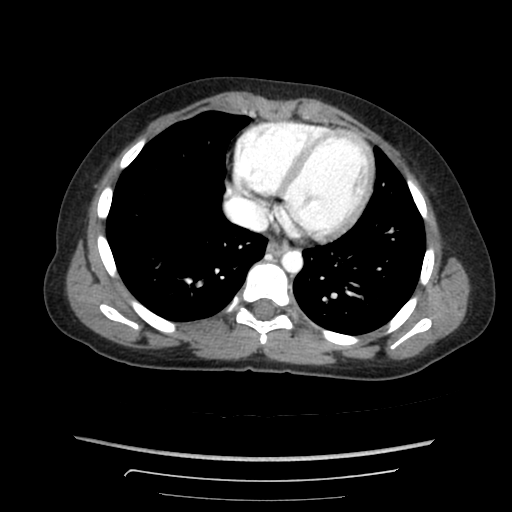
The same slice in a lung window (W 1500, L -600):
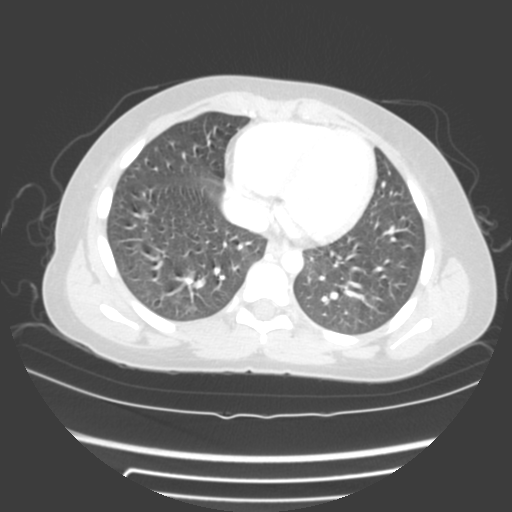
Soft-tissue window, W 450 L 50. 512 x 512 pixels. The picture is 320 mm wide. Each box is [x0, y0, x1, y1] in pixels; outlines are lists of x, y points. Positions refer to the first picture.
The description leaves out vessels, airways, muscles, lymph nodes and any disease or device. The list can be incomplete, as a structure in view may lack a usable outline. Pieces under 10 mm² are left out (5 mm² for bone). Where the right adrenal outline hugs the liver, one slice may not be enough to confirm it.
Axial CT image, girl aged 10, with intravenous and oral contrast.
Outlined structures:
Right lung: outline 207,112 243,116 247,120 225,148 217,203 228,222 261,237 265,246 261,256 248,266 240,286 220,309 203,317 171,319 143,303 124,281 108,240 108,216 121,176 146,145 175,124 with a hole 216,266 225,276 221,281 213,273 with a hole 190,273 205,279 205,284 191,293 181,281
Heart: outline 282,119 319,122 349,130 360,136 371,149 374,162 371,191 357,220 336,239 310,245 270,237 247,223 230,200 226,189 226,164 235,140 250,125
Spinal canal: outline 261,299 271,301 274,306 274,312 272,316 266,319 259,318 254,313 254,305 257,301
Esophagus: [268, 242, 282, 255]
Left lung: outline 379,152 401,176 421,218 423,257 413,290 389,319 369,331 344,333 319,324 303,310 294,293 294,282 304,268 308,251 342,237 364,213 374,193 376,155 with a hole 349,281 356,284 349,287 358,297 350,297 343,292 342,287 with a hole 333,290 338,293 338,298 324,303 321,297
Bones: outline 106,188 109,188 111,190 111,202 107,214 104,217 100,217 97,213 97,204 99,197; outline 100,236 104,238 107,242 113,258 115,265 113,275 111,275 107,271 99,255 97,241; outline 102,304 113,308 123,317 135,323 138,326 137,328 135,329 125,323 110,319 100,309 100,306; outline 141,141 143,141 143,144 138,153 128,164 122,167 120,163 123,156 132,147; outline 133,302 141,305 153,314 171,323 174,327 173,331 165,332 149,324 134,309 132,303; [228, 297, 237, 310]; outline 241,308 244,308 254,318 260,321 271,321 280,315 284,315 290,321 292,326 288,329 284,327 271,329 265,334 266,341 262,343 260,341 261,334 258,331 253,327 244,323 240,323 236,320 236,316; outline 266,263 274,264 279,267 286,277 288,286 286,290 288,302 284,305 279,305 270,298 266,297 248,301 243,296 250,271 256,265; outline 324,331 330,331 351,336 355,338 356,341 349,345 335,344 325,337; outline 414,298 416,303 407,319 394,330 388,331 392,319 406,303; outline 424,318 428,318 431,321 431,325 425,331 415,333 399,343 394,348 391,347 420,320; outline 409,181 417,188 424,199 426,205 425,217 422,215 414,201 408,184; outline 430,249 433,251 434,256 432,272 427,282 423,283 421,280 422,265 424,256 426,252
Skin surface: outline 217,76 262,78 334,88 379,106 417,131 440,154 456,178 487,248 493,270 495,299 485,328 470,342 427,367 404,377 382,381 293,373 138,367 105,357 64,333 46,308 44,279 56,245 62,200 76,170 104,133 136,106 180,84